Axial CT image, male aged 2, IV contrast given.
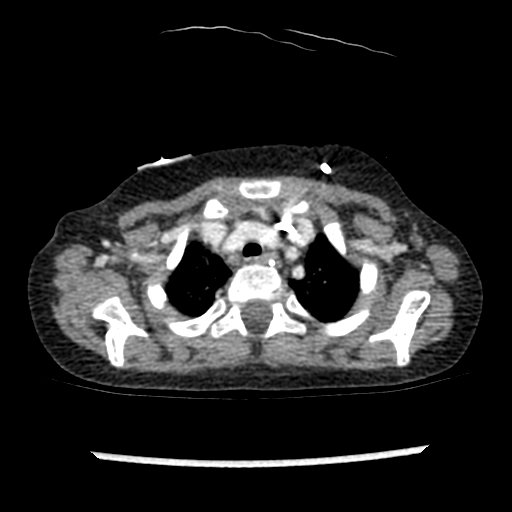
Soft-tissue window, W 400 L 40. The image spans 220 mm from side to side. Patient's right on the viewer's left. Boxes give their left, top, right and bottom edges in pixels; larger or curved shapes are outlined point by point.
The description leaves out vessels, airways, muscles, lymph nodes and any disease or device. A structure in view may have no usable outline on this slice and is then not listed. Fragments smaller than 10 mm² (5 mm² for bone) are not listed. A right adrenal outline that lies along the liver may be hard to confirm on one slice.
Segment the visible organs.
- Right lung: left=169, top=246, right=229, bottom=312
- Spinal canal: left=242, top=301, right=271, bottom=328
- Esophagus: left=261, top=250, right=281, bottom=268
- Left lung: outline (320, 238) (325, 240) (357, 278) (357, 286) (349, 305) (334, 319) (325, 319) (320, 316) (320, 309) (312, 298) (312, 293) (309, 288) (312, 284) (318, 282) (323, 287) (328, 282) (323, 273) (330, 266) (330, 257) (319, 245) (318, 239)
- Skeleton: outline (113, 297) (117, 297) (119, 299) (119, 302) (127, 312) (131, 322) (146, 334) (145, 336) (135, 334) (127, 336) (123, 344) (123, 363) (121, 365) (115, 365) (112, 363) (105, 344) (105, 336) (110, 328) (110, 324) (106, 320) (96, 318) (93, 315) (95, 308); left=148, top=284, right=165, bottom=308; left=166, top=227, right=188, bottom=268; outline (219, 300) (223, 301) (225, 308) (223, 312) (214, 320) (217, 321) (220, 318) (223, 318) (235, 304) (239, 309) (240, 318) (246, 331) (244, 335) (234, 328) (215, 337) (212, 335) (209, 325) (202, 333) (198, 335) (183, 336) (177, 334) (170, 327) (169, 325) (172, 322) (198, 318); left=204, top=199, right=227, bottom=218; left=228, top=265, right=280, bottom=301; left=239, top=181, right=280, bottom=200; outline (276, 303) (281, 304) (284, 312) (291, 320) (303, 324) (305, 327) (305, 331) (302, 333) (279, 331) (266, 337) (265, 335) (268, 330) (270, 322) (273, 318) (272, 306); left=283, top=201, right=307, bottom=217; left=286, top=295, right=307, bottom=315; left=324, top=222, right=345, bottom=253; outline (362, 310) (367, 310) (368, 315) (361, 323) (351, 331) (343, 335) (330, 335) (326, 331) (326, 327) (328, 325) (344, 320) (354, 314) (359, 313); left=360, top=263, right=377, bottom=293; outline (412, 291) (426, 292) (429, 295) (429, 302) (415, 323) (414, 332) (408, 346) (408, 359) (405, 363) (399, 364) (397, 362) (397, 352) (395, 346) (390, 339) (381, 339) (372, 342) (369, 339) (371, 336) (381, 333) (392, 326) (405, 296)
- Outer skin contour: outline (265, 144) (340, 144) (356, 148) (379, 162) (420, 208) (461, 242) (477, 271) (482, 294) (477, 326) (461, 357) (439, 374) (400, 385) (253, 392) (117, 388) (80, 379) (57, 364) (34, 327) (27, 284) (34, 258) (59, 222) (69, 213) (101, 199) (134, 171) (151, 162)